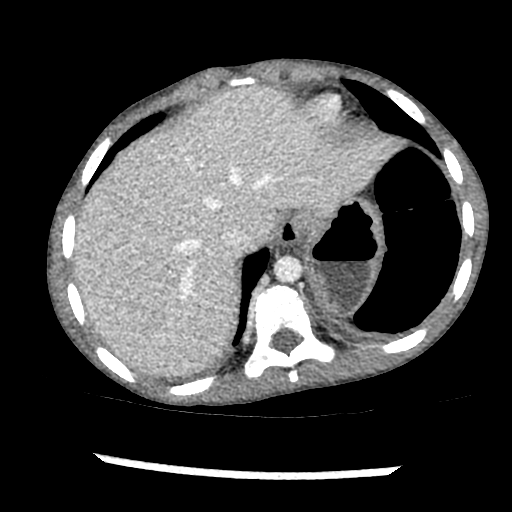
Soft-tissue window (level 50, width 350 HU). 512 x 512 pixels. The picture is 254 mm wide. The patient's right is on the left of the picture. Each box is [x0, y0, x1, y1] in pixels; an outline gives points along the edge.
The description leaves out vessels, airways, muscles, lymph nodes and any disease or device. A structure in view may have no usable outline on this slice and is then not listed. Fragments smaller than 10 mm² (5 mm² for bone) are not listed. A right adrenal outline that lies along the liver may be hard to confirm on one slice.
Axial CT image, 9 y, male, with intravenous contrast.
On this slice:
- Vertebral canal: outline 280,328 292,328 298,334 298,343 293,348 287,351 277,349 272,345 272,336 274,332
- Right lung: outline 158,113 163,113 164,117 148,131 136,137 122,149 120,149 113,156 109,164 98,175 96,175 96,172 106,153 118,139 141,120; outline 263,248 267,249 269,253 267,266 250,292 251,295 247,304 247,313 245,316 245,327 238,341 235,343 234,339 236,331 238,329 238,325 240,323 240,303 242,301 242,266 244,263 244,259 247,256 258,252; area 5.0 cm²
- Left lung: outline 343,80 356,80 386,96 423,128 434,142 438,154 435,154 420,143 407,137 381,129 357,97 346,88; area 5.4 cm²
- Heart: outline 321,80 337,82 360,103 370,121 370,127 364,135 349,141 336,141 322,133 306,118 297,102 298,92 304,86; area 7.8 cm²
- Esophagus: outline 287,215 296,215 299,218 302,236 301,243 299,246 293,249 278,249 275,247 274,243 276,230 280,220; area 2.0 cm²
- Liver: outline 255,85 295,92 294,101 301,115 323,137 334,143 355,142 374,128 409,143 395,151 359,191 340,200 326,214 306,211 281,213 267,243 237,260 233,321 227,340 212,364 200,373 182,379 146,377 128,367 107,346 80,298 74,273 75,232 80,206 89,189 117,155 173,113 211,94; area 126.6 cm²
- Stomach: outline 358,196 368,198 377,213 381,255 362,301 348,315 337,317 323,308 314,291 301,253 304,234 300,215 325,217 341,203; area 17.7 cm²
- Large bowel: outline 415,142 440,159 455,191 463,228 457,274 441,306 421,326 388,340 355,339 346,335 338,323 351,316 369,294 384,250 383,225 370,190 372,180 394,154; area 36.1 cm²
- Bone: outline 69,216 73,217 75,223 74,242 71,254 68,257 66,257 63,253 62,233 64,223; [67, 284, 84, 323]; outline 106,139 109,140 107,149 90,178 84,184 82,182 82,174 84,168 93,152; outline 99,348 107,350 114,357 117,358 127,368 131,374 133,381 129,381 112,371 99,358 97,354 97,350; outline 209,377 212,378 211,383 206,389 200,392 188,395 177,395 170,391 174,386 180,386 185,383; [231, 78, 253, 85]; outline 278,285 286,286 297,293 308,317 313,336 329,347 333,351 333,356 329,361 306,358 289,366 271,365 259,375 251,377 246,373 245,367 258,341 254,309 256,297 with a hole 286,326 297,330 304,337 304,340 288,356 268,346 270,336 279,327; [289, 371, 297, 381]; outline 418,330 424,330 425,334 423,338 413,347 407,350 389,353 385,351 383,348 383,346 412,334; outline 390,90 397,92 410,100 421,112 424,120 420,122 409,115 391,98 388,94; [444, 149, 462, 183]; outline 467,259 471,263 470,275 462,294 456,299 455,294 453,292 453,286 459,269; [462, 202, 474, 235]
- Body surface (skin): outline 279,58 336,62 377,76 421,104 457,141 477,172 487,202 487,241 473,290 459,315 432,345 411,360 371,377 220,407 167,405 140,397 96,368 73,344 56,316 48,290 46,263 50,227 58,202 98,137 135,103 201,70